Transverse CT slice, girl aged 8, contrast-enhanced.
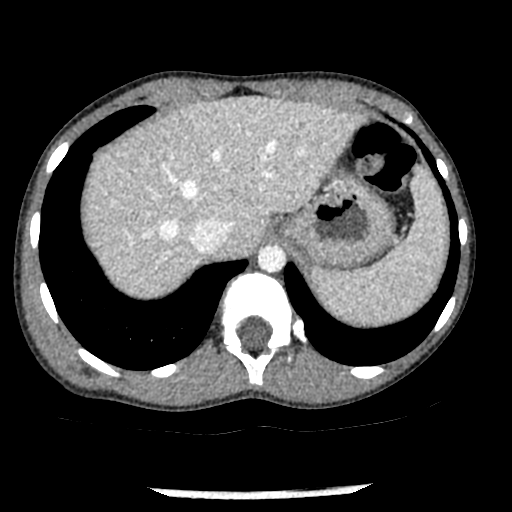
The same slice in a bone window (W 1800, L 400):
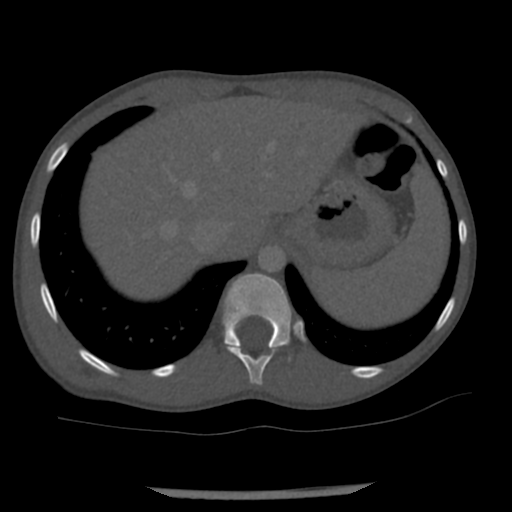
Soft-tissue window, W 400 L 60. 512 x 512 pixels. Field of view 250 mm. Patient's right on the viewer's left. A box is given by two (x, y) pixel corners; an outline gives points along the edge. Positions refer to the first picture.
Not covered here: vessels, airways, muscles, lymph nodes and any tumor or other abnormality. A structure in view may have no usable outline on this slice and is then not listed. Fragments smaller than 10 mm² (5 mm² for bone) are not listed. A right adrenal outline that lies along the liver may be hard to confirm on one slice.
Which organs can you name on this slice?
Spinal canal, right lung, left lung, liver, spleen, stomach and large intestine.
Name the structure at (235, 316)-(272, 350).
Spinal canal.
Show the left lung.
Outline (443, 187) (457, 222) (459, 259) (451, 294) (429, 332) (406, 353) (373, 365) (342, 363) (321, 353) (308, 338) (304, 320) (292, 304) (284, 278) (286, 267) (293, 265) (317, 305) (348, 328) (379, 330) (408, 320) (434, 297) (448, 265) (452, 222); (423, 148)-(437, 175).
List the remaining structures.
Right lung: outline (135, 106) (147, 106) (152, 111) (91, 152) (79, 191) (77, 215) (81, 240) (103, 279) (128, 300) (159, 302) (181, 290) (207, 266) (245, 261) (244, 267) (223, 286) (201, 340) (186, 355) (149, 369) (121, 367) (87, 349) (60, 316) (40, 262) (42, 205) (54, 171) (72, 145) (93, 126)
Liver: outline (242, 96) (271, 97) (336, 109) (365, 116) (369, 122) (358, 127) (315, 192) (300, 208) (291, 212) (274, 211) (268, 216) (263, 236) (251, 254) (237, 259) (212, 259) (232, 237) (234, 227) (220, 217) (200, 217) (189, 229) (190, 245) (199, 256) (188, 277) (175, 289) (156, 297) (137, 298) (124, 293) (106, 275) (83, 230) (81, 205) (93, 154) (160, 112)
Spleen: outline (417, 163) (432, 178) (446, 217) (447, 249) (440, 279) (427, 301) (406, 317) (372, 327) (347, 323) (328, 311) (321, 302) (311, 278) (311, 268) (315, 265) (325, 270) (348, 272) (369, 266) (396, 249) (408, 236) (416, 219) (410, 182) (414, 178) (412, 168)
Stomach: outline (333, 169) (350, 173) (378, 195) (393, 214) (393, 237) (388, 247) (375, 259) (357, 267) (333, 268) (316, 263) (305, 247) (280, 233) (281, 225) (290, 216) (307, 210) (341, 181) (338, 176) (327, 178)
Large intestine: outline (372, 121) (388, 124) (417, 151) (417, 159) (410, 167) (407, 189) (400, 195) (380, 193) (356, 175) (351, 143) (358, 130)
Bones: (29, 212)-(39, 247); (39, 283)-(57, 322); (46, 142)-(67, 172); (78, 349)-(118, 376); (152, 364)-(176, 377); outline (253, 273) (273, 278) (281, 286) (291, 311) (289, 342) (277, 347) (263, 370) (260, 385) (250, 382) (243, 362) (227, 349) (222, 322) (224, 300) (232, 283) (240, 276) with a hole (255, 314) (267, 320) (273, 328) (267, 343) (271, 353) (261, 355) (257, 359) (241, 351) (240, 341) (235, 332) (240, 320); (292, 320)-(305, 341); (351, 366)-(383, 378); (435, 298)-(454, 330); (437, 159)-(448, 177); (458, 219)-(467, 244)
Skin surface: outline (175, 70) (229, 75) (303, 71) (350, 74) (394, 91) (418, 112) (457, 174) (472, 225) (473, 266) (469, 289) (457, 319) (435, 348) (412, 370) (372, 395) (328, 408) (305, 409) (245, 399) (196, 410) (162, 411) (78, 395) (55, 381) (37, 362) (20, 327) (13, 287) (18, 219) (36, 166) (54, 137) (87, 106) (133, 80)